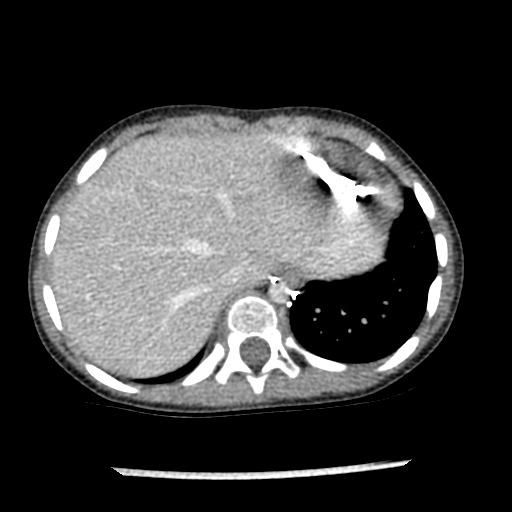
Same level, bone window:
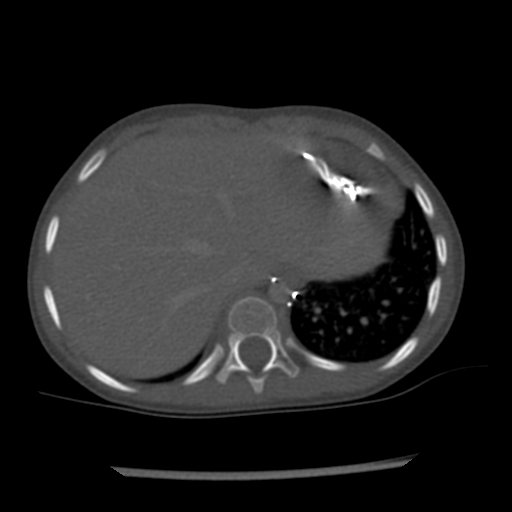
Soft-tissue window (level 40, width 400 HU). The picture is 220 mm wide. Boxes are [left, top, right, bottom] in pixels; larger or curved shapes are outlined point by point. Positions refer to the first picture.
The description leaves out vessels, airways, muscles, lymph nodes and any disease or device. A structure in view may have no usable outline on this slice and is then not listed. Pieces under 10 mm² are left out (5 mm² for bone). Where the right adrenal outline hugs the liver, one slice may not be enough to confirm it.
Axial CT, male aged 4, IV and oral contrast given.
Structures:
Liver: outline 202,134 280,134 316,142 311,151 293,157 297,170 329,201 308,257 314,276 310,277 290,263 280,262 261,281 238,287 227,296 205,339 187,357 148,377 114,373 76,351 62,322 52,261 66,211 102,165 130,141 147,135
Right lung: outline 196,357 197,361 195,364 186,372 169,380 156,380 163,376 176,372 187,365
Vertebral canal: [241, 337, 269, 368]
Esophagus: [278, 268, 305, 287]
Left lung: outline 408,191 421,209 435,250 435,275 427,287 425,307 417,325 401,344 376,359 341,361 311,351 298,339 290,322 296,297 304,294 312,282 351,280 372,274 387,262 392,234 404,212
Bone: [43, 285, 61, 329]; [44, 215, 59, 254]; [77, 149, 106, 183]; outline 87,364 98,368 119,382 135,388 137,391 126,392 106,385 96,379 88,371 86,368; outline 216,344 219,344 223,348 223,355 217,361 211,372 206,377 194,384 184,385 183,382 185,379 214,350; outline 248,296 259,298 272,307 276,318 275,328 280,334 281,344 288,357 298,368 294,377 289,377 279,367 270,369 259,393 254,391 245,378 245,374 239,370 232,371 224,383 216,379 230,350 228,337 232,330 228,325 229,312 237,301 with a hole 252,335 263,338 271,350 269,359 261,372 255,376 250,374 249,368 239,356 240,343; outline 288,338 291,338 300,350 323,359 342,364 345,367 340,371 330,371 314,366 302,352 295,347 291,347 286,344 286,340; [366, 142, 384, 159]; outline 413,337 416,337 418,339 418,342 413,351 406,358 393,367 384,370 379,369 408,340; [414, 182, 434, 218]; [427, 276, 441, 316]; [435, 234, 447, 265]
Body surface (skin): outline 178,104 332,108 370,122 410,156 443,200 457,230 463,258 461,292 451,323 438,344 418,365 391,385 356,399 202,417 149,413 110,401 83,386 56,362 37,332 28,294 30,249 41,212 67,170 106,129 137,112